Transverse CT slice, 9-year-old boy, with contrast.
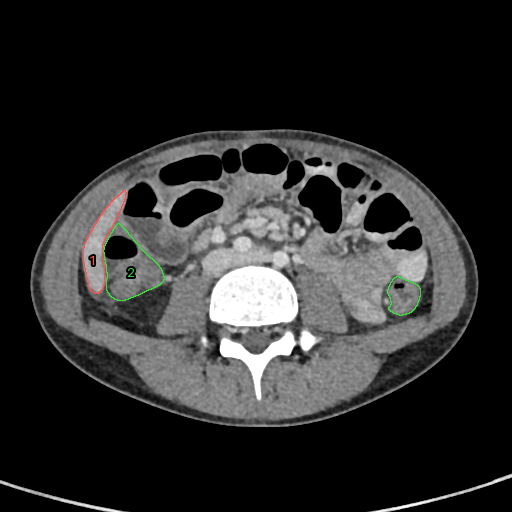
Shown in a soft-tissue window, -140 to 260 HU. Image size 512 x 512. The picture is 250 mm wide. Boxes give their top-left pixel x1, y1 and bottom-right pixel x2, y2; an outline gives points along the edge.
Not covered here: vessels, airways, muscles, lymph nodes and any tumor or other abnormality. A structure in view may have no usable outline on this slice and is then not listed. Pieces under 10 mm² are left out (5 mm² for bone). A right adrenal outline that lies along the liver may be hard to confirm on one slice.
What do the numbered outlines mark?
1: liver
2: large intestine
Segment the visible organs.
- Liver: outline [123, 190, 126, 192, 125, 199, 102, 245, 104, 284, 98, 293, 94, 293, 90, 290, 86, 278, 83, 262, 84, 243, 104, 209]
- Large intestine: outline [117, 223, 159, 265, 164, 276, 159, 285, 125, 300, 114, 299, 106, 290, 107, 273, 103, 249]; x1=387 y1=276 x2=420 y2=315
- Small intestine: outline [258, 142, 271, 142, 291, 154, 318, 154, 354, 162, 386, 183, 407, 204, 425, 239, 427, 269, 419, 281, 398, 274, 388, 281, 380, 293, 387, 315, 383, 324, 368, 324, 356, 319, 346, 307, 336, 285, 307, 267, 300, 250, 316, 226, 286, 191, 249, 200, 239, 210, 238, 218, 229, 224, 221, 225, 213, 217, 206, 218, 189, 244, 185, 261, 180, 264, 157, 260, 119, 220, 128, 197, 129, 184, 148, 170, 176, 158] with a hole [344, 225, 360, 226, 364, 237, 374, 243, 373, 247, 367, 253, 352, 258, 334, 255, 327, 241]
- Bones: outline [247, 266, 274, 269, 287, 279, 296, 294, 297, 302, 297, 312, 291, 320, 257, 326, 236, 326, 211, 319, 210, 300, 216, 284, 226, 274]; outline [286, 332, 290, 332, 292, 334, 295, 343, 289, 354, 275, 355, 267, 362, 260, 378, 261, 396, 258, 399, 255, 393, 252, 374, 248, 366, 239, 358, 223, 356, 220, 352, 221, 341, 223, 338, 226, 338, 232, 342, 240, 344, 251, 354, 260, 354, 271, 343, 279, 340]; x1=300 y1=331 x2=315 y2=350
- Skin surface: outline [224, 130, 305, 130, 342, 138, 395, 161, 438, 198, 471, 248, 477, 270, 477, 296, 460, 338, 436, 364, 402, 387, 345, 413, 299, 425, 247, 427, 192, 419, 129, 397, 88, 376, 56, 349, 34, 310, 30, 277, 38, 246, 57, 216, 87, 184, 116, 163, 180, 136]